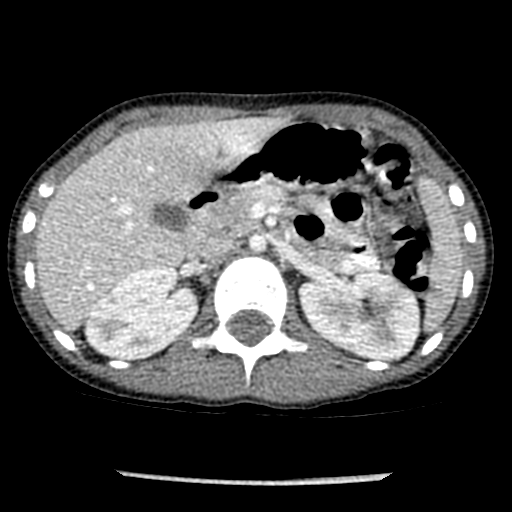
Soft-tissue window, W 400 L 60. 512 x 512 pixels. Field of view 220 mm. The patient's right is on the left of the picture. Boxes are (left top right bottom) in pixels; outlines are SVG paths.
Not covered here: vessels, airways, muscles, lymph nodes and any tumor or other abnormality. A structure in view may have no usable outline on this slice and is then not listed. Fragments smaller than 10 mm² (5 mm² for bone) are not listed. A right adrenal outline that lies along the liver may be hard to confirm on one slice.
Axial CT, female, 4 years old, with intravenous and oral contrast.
Anatomy:
- Vertebral canal: (232 311 268 343)
- Liver: outline M258 117L285 118L287 121L264 134L181 202L158 201L151 208L153 222L185 248L177 265L147 266L127 272L94 304L78 327L70 331L65 329L44 301L36 255L42 215L67 177L111 141L133 130Z
- Gallbladder: (153 203 185 227)
- Spleen: outline M423 178L437 182L447 197L457 226L461 250L460 280L455 300L442 324L430 334L425 330L424 318L433 248L430 226L417 189V181Z
- Stomach: outline M306 118L342 122L365 131L368 158L360 176L332 189L313 191H303L280 181H267L240 191H227L217 185V172L249 153L272 131L293 120Z
- Pancreas: outline M264 186H274L282 191L283 200L278 207L274 208L265 200L255 201L251 206L252 225L241 235H223L206 230L203 220L204 210L212 208L246 190Z
- Duodenum: outline M203 186L212 187L217 192L218 198L212 204L202 207L194 215V220L200 239V258L199 261L192 262L188 259L186 255L187 249L183 239L184 231L187 224V216L184 209V204L188 197L194 191Z
- Small bowel: outline M344 186L362 190L369 200L375 271L345 273L330 269L294 248L282 235L280 219L288 192H321Z
- Large bowel: outline M381 138L403 144L417 162L414 185L427 223L431 248L423 299L402 280L379 271L372 204L360 181L370 165L373 146Z
- Right kidney: outline M151 265H164L175 270L178 275L175 290L191 287L199 294L196 314L173 339L149 356L124 360L98 352L85 334L87 314L125 276Z
- Left kidney: outline M367 274L393 278L404 285L417 302L420 316L417 342L401 357L373 359L340 349L314 330L300 301L298 289L305 284L333 287Z
- Bone: (22 212 35 232); (24 262 35 288); (38 184 53 196); (54 330 74 349); (110 360 127 368); outline M243 258L267 260L278 270L287 301L277 330L291 340L307 346L303 351L283 348L277 353L259 356L251 368L249 378L246 377L243 358L238 354L222 352L215 345L194 347L192 344L194 339L209 337L220 327L221 322L214 305L216 285L224 270L235 260Z with a hole M244 308L262 311L277 326L253 347L241 344L223 325L232 314Z; (370 362 384 369); (422 333 441 354); (449 184 463 205); (462 270 473 296); (464 222 475 242)
- Body surface (skin): outline M180 91L357 93L404 110L439 139L477 188L489 217L493 240L492 276L483 309L467 337L442 366L407 387L327 407L292 410L253 405L208 407L120 397L81 383L44 352L16 308L4 263L10 219L20 192L50 154L104 110L139 96Z